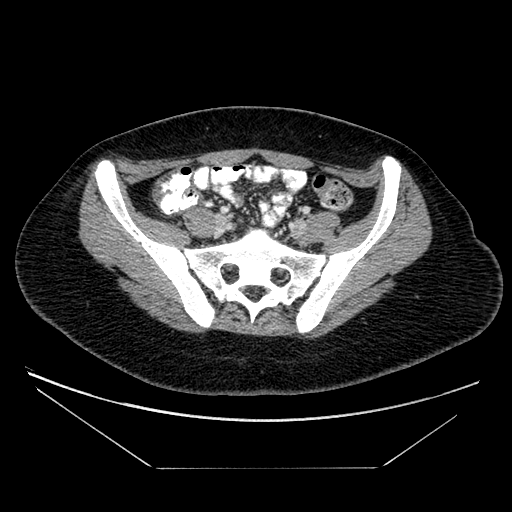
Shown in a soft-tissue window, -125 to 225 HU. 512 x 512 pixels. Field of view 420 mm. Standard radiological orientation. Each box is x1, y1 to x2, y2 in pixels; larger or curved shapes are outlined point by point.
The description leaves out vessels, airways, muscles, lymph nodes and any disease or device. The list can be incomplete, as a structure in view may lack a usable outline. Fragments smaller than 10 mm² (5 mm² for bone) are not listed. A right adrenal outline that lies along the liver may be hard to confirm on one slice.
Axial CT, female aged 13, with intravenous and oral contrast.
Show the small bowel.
Outline [235, 163, 253, 163, 288, 170, 301, 169, 307, 173, 305, 184, 296, 193, 284, 216, 274, 228, 262, 225, 258, 201, 269, 199, 273, 192, 286, 189, 279, 176, 264, 183, 252, 181, 244, 174, 239, 176, 231, 187, 243, 198, 243, 204, 240, 207, 236, 207, 228, 199, 214, 191, 199, 190, 192, 180, 197, 168]; area 23.1 cm².
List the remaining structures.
Large bowel: x1=152 y1=166 x2=200 y2=217; x1=311 y1=174 x2=354 y2=211; area 20.2 cm²
Bone: outline [387, 157, 400, 167, 393, 217, 386, 230, 338, 286, 320, 321, 303, 332, 298, 329, 296, 319, 319, 282, 320, 274, 289, 304, 280, 300, 274, 306, 266, 306, 252, 321, 244, 304, 237, 300, 229, 301, 226, 294, 220, 299, 186, 258, 188, 273, 214, 311, 210, 324, 206, 327, 200, 325, 186, 311, 172, 281, 141, 242, 112, 213, 95, 176, 102, 161, 106, 160, 113, 166, 128, 215, 152, 241, 172, 246, 183, 254, 185, 249, 237, 242, 260, 230, 293, 250, 323, 255, 325, 262, 320, 274, 331, 255, 357, 247, 373, 228, 383, 199, 385, 179, 382, 163] with a hole [230, 262, 239, 267, 240, 277, 227, 285, 219, 268] with a hole [273, 267, 287, 269, 291, 274, 290, 281, 281, 288, 269, 280] with a hole [246, 284, 264, 285, 270, 292, 254, 303, 238, 290]
Body surface (skin): outline [222, 106, 277, 106, 308, 110, 374, 130, 417, 153, 463, 205, 476, 234, 497, 259, 503, 292, 490, 324, 470, 341, 428, 361, 347, 387, 297, 395, 195, 395, 136, 379, 95, 357, 40, 318, 27, 303, 18, 284, 15, 255, 22, 228, 46, 193, 81, 154, 107, 138, 163, 118]